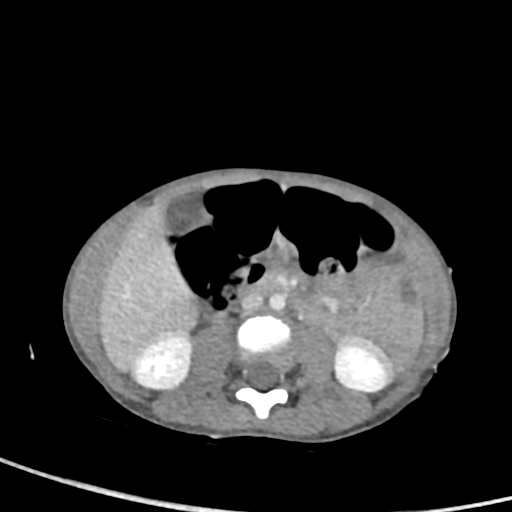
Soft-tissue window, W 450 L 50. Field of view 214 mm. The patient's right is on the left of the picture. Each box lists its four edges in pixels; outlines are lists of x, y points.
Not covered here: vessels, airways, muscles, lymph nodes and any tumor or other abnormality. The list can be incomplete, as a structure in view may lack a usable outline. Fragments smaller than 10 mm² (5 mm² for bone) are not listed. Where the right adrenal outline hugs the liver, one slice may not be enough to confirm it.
CT, axial slice, girl aged 4, contrast given.
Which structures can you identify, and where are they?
[{"structure": "liver", "location": ["outline (156, 203) (163, 205) (163, 240) (195, 303) (197, 320) (188, 330) (167, 331) (145, 341) (134, 353) (128, 371) (124, 373) (112, 364) (102, 345) (100, 310) (104, 285) (122, 239) (137, 218)"]},
{"structure": "gallbladder", "location": ["outline (189, 190) (195, 190) (200, 193) (199, 198) (204, 212) (204, 219) (202, 223) (187, 231) (179, 233) (165, 230) (163, 225) (163, 218) (168, 200) (175, 194)"]},
{"structure": "duodenum", "location": ["left=239, top=279, right=290, bottom=298"]},
{"structure": "small intestine", "location": ["outline (409, 260) (415, 268) (423, 308) (423, 342) (417, 355) (406, 347) (385, 347) (355, 333) (343, 334) (332, 341) (317, 325) (307, 323) (292, 303) (299, 296) (313, 295) (336, 314) (338, 301) (317, 290) (312, 280) (340, 279) (366, 270) (402, 265)"]},
{"structure": "large intestine", "location": ["outline (257, 178) (305, 184) (371, 205) (397, 228) (408, 249) (406, 260) (395, 265) (361, 269) (340, 277) (310, 278) (298, 271) (287, 247) (276, 243) (271, 249) (269, 276) (239, 289) (239, 315) (221, 318) (206, 314) (174, 262) (164, 232) (182, 234) (205, 221) (201, 195) (206, 188)", "outline (389, 348) (403, 348) (408, 350) (413, 355) (412, 370) (406, 380) (403, 382) (398, 382) (396, 379) (396, 368) (392, 358) (387, 351)"]},
{"structure": "right kidney", "location": ["outline (172, 332) (187, 334) (191, 339) (189, 369) (185, 378) (177, 386) (167, 389) (153, 389) (140, 385) (130, 374) (130, 367) (136, 354) (151, 340)"]},
{"structure": "left kidney", "location": ["outline (347, 335) (365, 338) (378, 345) (385, 352) (393, 365) (395, 374) (391, 384) (374, 392) (363, 392) (342, 385) (336, 380) (334, 375) (335, 346) (341, 337)"]},
{"structure": "bones", "location": ["outline (246, 387) (251, 388) (260, 393) (267, 393) (274, 389) (283, 389) (287, 393) (287, 399) (283, 403) (275, 403) (269, 409) (266, 417) (259, 418) (254, 408) (248, 402) (240, 400) (236, 397) (236, 393) (240, 389)", "outline (268, 315) (280, 320) (289, 328) (288, 339) (271, 349) (263, 351) (252, 352) (242, 347) (238, 340) (238, 331) (240, 327) (249, 318)"]},
{"structure": "skin surface", "location": ["outline (218, 169) (279, 170) (352, 184) (402, 210) (437, 245) (447, 262) (455, 288) (456, 318) (451, 343) (427, 386) (417, 391) (385, 422) (357, 435) (319, 444) (218, 439) (182, 433) (146, 421) (125, 409) (108, 394) (75, 353) (64, 326) (63, 291) (71, 264) (84, 242) (105, 219) (144, 192) (182, 176)"]}]